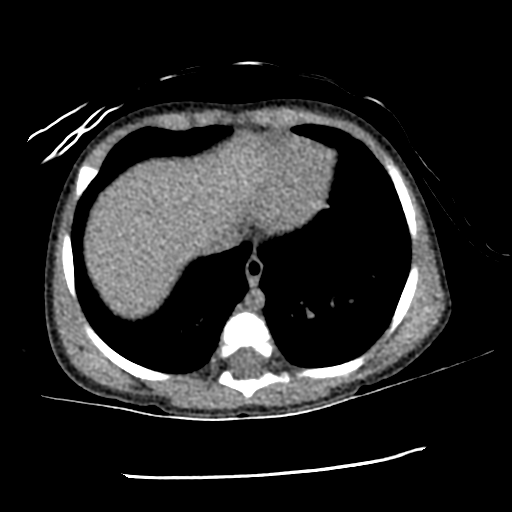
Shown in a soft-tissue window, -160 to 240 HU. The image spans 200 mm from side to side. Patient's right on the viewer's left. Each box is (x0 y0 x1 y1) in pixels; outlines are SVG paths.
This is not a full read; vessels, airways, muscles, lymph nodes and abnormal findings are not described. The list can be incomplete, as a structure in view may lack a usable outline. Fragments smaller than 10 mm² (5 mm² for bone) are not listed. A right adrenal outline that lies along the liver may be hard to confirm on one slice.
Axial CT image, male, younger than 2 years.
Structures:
Spinal canal: (232 348 262 379)
Right lung: outline M207 127H221L228 131L191 153L148 155L119 171L95 194L81 231V261L91 289L114 318L130 324L153 318L168 303L197 260L242 244L250 246L243 264L247 290L227 316L209 358L190 371H161L120 354L90 324L76 290L72 249L74 218L83 194L106 157L129 134L141 128L185 132Z
Left lung: outline M305 124L340 130L358 140L373 155L393 185L409 235V270L387 326L358 355L320 367L297 365L286 358L266 320V294L260 286L264 262L259 249L303 230L320 213L332 207L340 154L334 145L301 135L295 130Z with a hole M301 299L316 315L312 320L305 318L299 304Z
Heart: outline M280 130L332 148L337 160L329 192L319 211L288 233L266 236L252 225L248 206L264 177V139L270 132Z
Esophagus: (245 255 262 287)
Liver: outline M248 130L266 132L261 143L263 175L246 206L250 225L266 240L259 243L244 240L226 249L195 257L183 269L165 301L146 317L127 319L112 312L90 280L83 251L86 223L98 196L116 177L139 162L158 157L193 156L232 134Z
Bones: (62 236 73 294); (77 166 96 194); outline M87 328H89L109 348L123 358L148 370L163 374L167 377L165 379L160 380H150L138 377L126 371L114 363L99 349L88 335L86 330Z; outline M224 372H228L234 380L259 379L267 373L282 378L286 375L288 380L270 383L258 388L250 396L246 397L241 391L231 388L220 382V377Z; (222 312 271 356); (301 359 362 378); outline M388 166L393 167L397 171L408 193L415 215L416 230L414 235L410 230L406 214Z; (392 268 417 329)
Skin surface: outline M276 98L311 100L342 108L368 124L401 159L425 201L445 272L449 313L439 334L410 365L395 375L334 405L283 417L219 421L182 419L100 397L77 385L58 362L50 343L44 309V276L56 211L82 147L109 122L158 104H226Z